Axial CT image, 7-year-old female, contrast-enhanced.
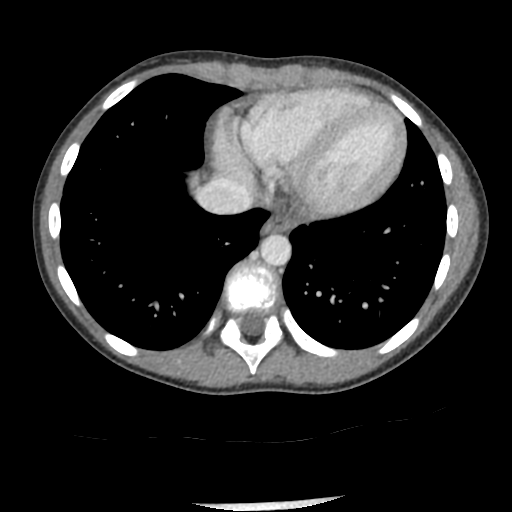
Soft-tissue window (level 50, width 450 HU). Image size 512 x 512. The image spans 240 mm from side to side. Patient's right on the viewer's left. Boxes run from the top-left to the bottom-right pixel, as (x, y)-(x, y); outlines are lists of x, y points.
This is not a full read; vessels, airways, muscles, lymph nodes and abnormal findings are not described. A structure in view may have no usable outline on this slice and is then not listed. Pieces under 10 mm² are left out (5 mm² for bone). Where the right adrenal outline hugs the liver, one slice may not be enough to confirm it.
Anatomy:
[{"structure": "vertebral canal", "location": ["(239, 311)-(264, 335)"]},
{"structure": "right lung", "location": ["outline (164, 74) (181, 74) (239, 92) (236, 97) (218, 105) (205, 120) (201, 162) (196, 167) (179, 170) (186, 196) (196, 206) (216, 216) (235, 216) (255, 208) (268, 215) (257, 232) (257, 244) (225, 273) (221, 292) (203, 326) (180, 345) (169, 349) (149, 349) (110, 332) (84, 304) (62, 257) (60, 205) (66, 180) (80, 148) (98, 121) (135, 88) with a hole (154, 297) (159, 301) (162, 313) (156, 318) (153, 309) (146, 306)"]},
{"structure": "left lung", "location": ["outline (407, 121) (415, 125) (435, 157) (445, 200) (445, 234) (433, 280) (413, 316) (388, 337) (366, 347) (327, 345) (299, 325) (286, 302) (282, 281) (294, 253) (290, 235) (299, 226) (343, 218) (380, 200) (404, 167) (408, 153) with a hole (331, 285) (336, 295) (344, 299) (341, 304) (333, 306) (327, 300)"]},
{"structure": "heart", "location": ["outline (322, 83) (353, 84) (372, 90) (392, 104) (402, 116) (406, 131) (403, 163) (394, 181) (377, 199) (341, 215) (302, 221) (270, 207) (254, 206) (242, 185) (208, 166) (204, 132) (207, 121) (219, 107) (258, 92)"]},
{"structure": "esophagus", "location": ["(260, 214)-(296, 235)"]},
{"structure": "bone", "location": ["(48, 205)-(59, 236)", "(58, 268)-(77, 302)", "(61, 144)-(78, 173)", "(104, 82)-(133, 107)", "(106, 335)-(135, 355)", "outline (272, 317) (277, 320) (281, 335) (279, 340) (259, 361) (255, 370) (252, 371) (246, 361) (233, 348) (223, 341) (221, 333) (226, 324) (231, 320) (237, 325) (239, 330) (239, 338) (241, 341) (249, 345) (256, 345) (264, 340) (266, 324)", "(228, 268)-(273, 309)", "outline (286, 312) (288, 312) (291, 315) (297, 325) (307, 335) (320, 344) (331, 349) (334, 353) (332, 355) (324, 356) (312, 353) (302, 348) (295, 340) (286, 325) (284, 320) (284, 314)", "(381, 320)-(417, 352)", "(393, 97)-(420, 123)", "(435, 256)-(449, 286)", "(438, 155)-(451, 182)", "(446, 206)-(457, 235)"]},
{"structure": "body surface (skin)", "location": ["outline (190, 50) (265, 57) (317, 55) (369, 66) (414, 94) (459, 142) (477, 173) (485, 195) (488, 212) (486, 248) (477, 276) (458, 309) (442, 329) (407, 360) (366, 383) (330, 393) (199, 393) (155, 381) (118, 365) (92, 346) (54, 303) (38, 267) (33, 236) (34, 197) (52, 148) (74, 117) (118, 76) (157, 56)"]}]